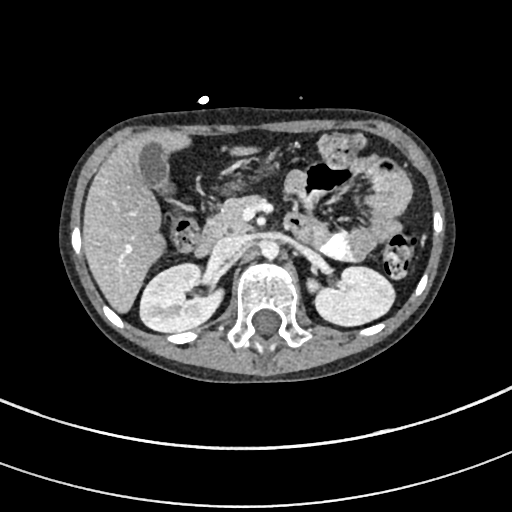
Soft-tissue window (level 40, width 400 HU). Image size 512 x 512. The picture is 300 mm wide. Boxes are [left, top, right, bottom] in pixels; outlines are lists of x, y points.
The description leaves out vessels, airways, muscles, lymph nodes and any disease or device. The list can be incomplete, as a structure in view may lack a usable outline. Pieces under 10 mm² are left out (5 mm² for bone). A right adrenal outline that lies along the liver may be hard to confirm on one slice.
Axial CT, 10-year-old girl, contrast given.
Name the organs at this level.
Liver, gallbladder, right kidney, large intestine, duodenum, pancreas, stomach, spinal canal, small intestine and left kidney.
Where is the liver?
Outline 154,129 176,131 189,136 191,141 181,149 169,151 163,142 150,139 137,151 137,175 157,200 161,218 158,232 166,246 147,270 130,308 120,313 102,293 86,260 83,245 85,205 94,178 109,153 126,138; [229, 146, 261, 155].
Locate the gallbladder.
Outline 150,141 162,143 167,150 167,178 174,184 176,188 176,191 171,195 161,196 152,188 146,187 138,173 136,160 139,150 145,143.
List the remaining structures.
Right kidney: outline 183,263 195,264 200,270 198,280 186,293 187,300 211,294 220,287 225,290 223,298 215,311 195,327 180,332 154,330 148,327 140,317 140,303 144,289 148,282 161,271
Large intestine: outline 180,215 193,217 197,221 200,230 199,243 189,252 179,252 175,248 170,236 170,224 173,219; outline 334,132 347,134 360,132 365,137 364,147 357,153 353,161 348,166 343,168 332,168 324,160 318,149 318,140 320,137 326,133; outline 398,232 406,236 415,236 417,238 417,244 414,247 414,251 405,276 400,279 392,279 388,277 383,270 383,253 390,238
Duodenum: outline 203,230 206,230 208,232 209,236 215,240 215,243 204,257 198,258 195,256 194,252 201,242; outline 287,212 296,212 308,217 311,225 311,238 308,243 296,238 285,224 284,217
Pancreas: outline 251,195 259,196 262,199 262,202 258,204 248,205 240,213 242,221 245,224 249,224 251,226 248,231 220,238 216,238 210,235 210,232 205,227 205,224 210,218 216,215 221,210 222,205 228,198 239,198
Stomach: outline 267,164 272,165 275,168 275,175 265,176 257,183 249,184 243,191 235,195 225,196 220,192 220,187 225,182 239,178 246,179 257,168
Spinal canal: outline 261,311 270,311 278,316 279,324 274,332 270,334 262,334 256,329 254,325 254,318
Small intestine: outline 375,152 396,162 411,182 412,198 398,217 402,230 391,234 360,262 334,259 311,245 311,218 296,196 284,192 284,176 293,168 304,171 316,161 324,162 333,170 346,169 359,156 368,157
Left kidney: outline 352,266 371,268 379,273 392,286 395,298 383,315 360,325 343,326 327,321 317,312 315,295 309,293 305,285 306,279 311,277 325,288 343,289 341,274 343,270
Bones: [72, 229, 80, 250]; [104, 307, 122, 326]; [169, 332, 195, 343]; outline 260,264 271,264 282,268 291,278 296,293 295,321 309,335 309,338 299,345 291,346 280,335 281,316 269,307 263,307 253,314 251,318 253,333 246,345 237,347 228,337 238,318 240,279 250,267; [362, 324, 382, 335]; [416, 277, 427, 293]; [434, 214, 441, 230]
Skin surface: outline 230,106 256,109 357,108 376,112 408,128 437,159 453,207 453,253 439,290 427,310 384,351 354,367 317,379 279,383 212,383 177,375 131,355 119,347 86,312 68,278 58,243 64,193 80,157 103,132 129,118 156,112